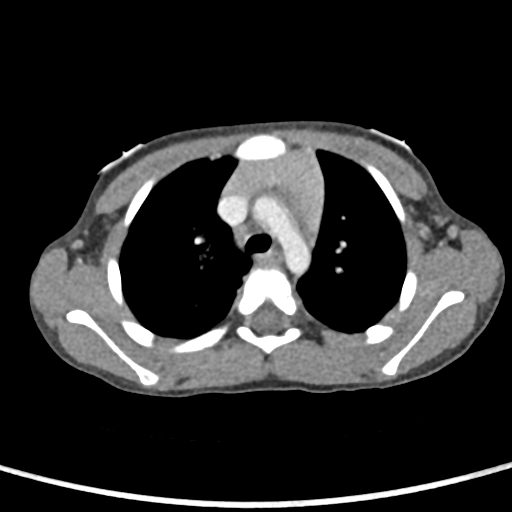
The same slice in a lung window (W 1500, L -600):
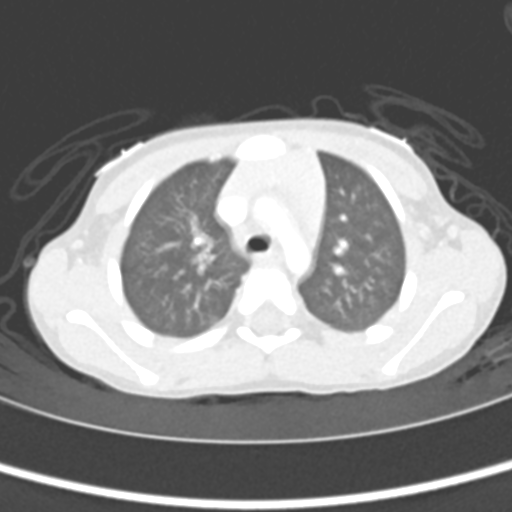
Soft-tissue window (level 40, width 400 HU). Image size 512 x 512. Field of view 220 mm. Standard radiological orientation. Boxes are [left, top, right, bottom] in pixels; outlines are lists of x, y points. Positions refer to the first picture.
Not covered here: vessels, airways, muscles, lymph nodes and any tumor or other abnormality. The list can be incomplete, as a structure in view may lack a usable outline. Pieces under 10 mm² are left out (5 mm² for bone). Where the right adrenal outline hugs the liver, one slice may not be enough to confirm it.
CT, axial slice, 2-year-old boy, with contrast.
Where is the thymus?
Outline 297,152 310,154 315,159 323,182 321,214 312,247 306,243 292,211 280,197 269,193 253,197 245,194 222,194 242,162 270,160.
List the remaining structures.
- Spinal canal: outline 263,306 274,307 279,312 281,318 281,325 276,332 262,333 254,328 252,324 253,316 255,312
- Right lung: outline 225,157 235,163 219,192 215,214 229,229 231,244 240,253 245,252 246,244 253,236 266,236 267,247 264,251 248,255 249,268 241,276 229,309 220,320 192,337 156,333 138,319 124,295 120,272 124,242 142,205 162,180 190,162 204,159 213,162 with a hole 197,232 203,233 211,244 211,257 201,262 198,256 206,246 193,244 193,236
- Left lung: outline 321,151 353,163 370,177 393,211 403,239 405,271 397,299 375,322 357,331 336,329 316,317 308,310 298,290 299,283 313,269 326,208 326,180 318,157 with a hole 342,238 348,242 348,248 338,256 333,248
- Esophagus: [267, 249, 284, 265]
- Skeleton: outline 77,309 85,312 107,337 128,358 142,368 148,370 157,376 157,380 151,384 143,383 140,380 140,377 136,371 114,351 94,329 82,323 69,321 66,316 67,314; [108, 260, 121, 303]; [122, 321, 152, 346]; outline 150,180 152,183 149,191 130,221 126,224 126,214 132,200 138,191; [175, 329, 224, 351]; outline 257,136 270,136 280,140 284,145 284,151 274,157 262,159 245,159 240,157 237,154 239,147 247,140; outline 240,327 246,327 257,338 262,338 265,336 280,337 283,336 291,328 295,328 298,330 299,334 296,338 291,341 281,344 267,352 261,347 244,339 238,333 238,329; outline 258,269 277,270 285,277 290,286 290,295 295,304 295,310 293,313 287,314 269,297 266,297 248,314 244,314 240,311 239,303 244,294 244,286 250,275; [366, 325, 392, 343]; outline 369,166 376,169 389,183 403,211 404,218 402,220 396,213 386,194 369,170; outline 450,291 461,292 463,294 462,300 448,305 441,310 428,324 420,337 402,356 395,372 393,374 385,373 382,370 384,366 408,345 426,322 442,296; [400, 272, 416, 310]
- Outer skin contour: outline 284,120 342,122 396,138 422,162 445,200 488,236 500,254 506,277 497,306 474,342 454,361 419,379 390,387 333,392 256,391 179,397 145,395 115,387 61,358 35,322 29,298 30,281 45,249 79,216 103,169 131,148 173,132